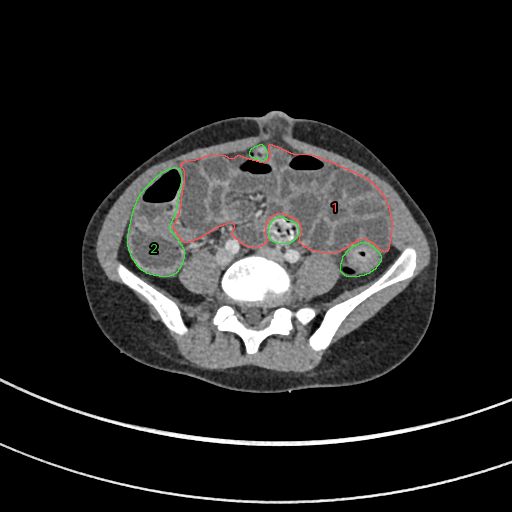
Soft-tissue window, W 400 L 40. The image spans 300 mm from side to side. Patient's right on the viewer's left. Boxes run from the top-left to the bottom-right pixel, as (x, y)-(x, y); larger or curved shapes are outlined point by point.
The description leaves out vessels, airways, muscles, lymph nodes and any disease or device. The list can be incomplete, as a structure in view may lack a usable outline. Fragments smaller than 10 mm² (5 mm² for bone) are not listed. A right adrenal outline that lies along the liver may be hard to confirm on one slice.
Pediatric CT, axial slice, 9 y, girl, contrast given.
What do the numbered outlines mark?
1: small intestine
2: large intestine
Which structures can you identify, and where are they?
Large intestine: outline (173, 167) (181, 172) (181, 184) (175, 215) (169, 227) (185, 253) (176, 273) (159, 276) (146, 273) (136, 265) (128, 250) (127, 234) (132, 211) (140, 193) (157, 175); (249, 144)-(267, 160); outline (278, 216) (282, 216) (288, 220) (291, 220) (295, 222) (298, 226) (298, 235) (290, 243) (277, 243) (269, 238) (268, 226) (270, 222); outline (360, 242) (365, 242) (372, 245) (380, 253) (381, 261) (376, 268) (369, 273) (359, 276) (346, 276) (340, 271) (340, 263) (342, 256) (348, 249)
Small intestine: outline (269, 144) (294, 154) (317, 156) (371, 181) (385, 197) (391, 214) (388, 250) (382, 251) (366, 239) (334, 253) (308, 249) (299, 241) (299, 223) (282, 213) (267, 221) (267, 240) (258, 247) (248, 247) (236, 239) (231, 234) (232, 223) (221, 225) (192, 241) (182, 241) (173, 228) (184, 182) (180, 164) (207, 155) (229, 158) (240, 155) (265, 162) (270, 155)
Bones: outline (121, 266) (176, 305) (179, 311) (181, 321) (185, 327) (184, 332) (178, 333) (168, 327) (153, 304) (143, 294) (122, 280) (119, 274) (119, 268); outline (223, 306) (230, 307) (233, 310) (233, 314) (237, 320) (246, 329) (255, 331) (260, 331) (268, 327) (273, 319) (275, 311) (280, 308) (285, 308) (291, 313) (291, 328) (286, 334) (272, 333) (266, 336) (259, 343) (256, 351) (249, 353) (243, 339) (237, 333) (233, 331) (221, 330) (214, 323) (214, 318) (218, 310); outline (253, 256) (271, 260) (285, 271) (289, 279) (289, 284) (284, 291) (276, 293) (268, 290) (262, 299) (254, 301) (235, 299) (226, 293) (222, 287) (222, 280) (225, 273) (239, 260); (296, 308)-(314, 323); outline (406, 249) (412, 249) (415, 252) (415, 267) (412, 274) (405, 279) (379, 289) (361, 301) (342, 320) (329, 343) (324, 348) (314, 349) (310, 345) (310, 338) (322, 324) (328, 310) (337, 304) (356, 296) (373, 285) (391, 268)
Skin surface: outline (270, 112) (321, 122) (357, 140) (397, 179) (433, 231) (437, 272) (429, 324) (413, 351) (393, 369) (375, 379) (348, 386) (284, 393) (226, 389) (133, 359) (109, 340) (90, 309) (82, 274) (82, 246) (88, 224) (108, 194) (141, 164) (182, 136) (220, 120)